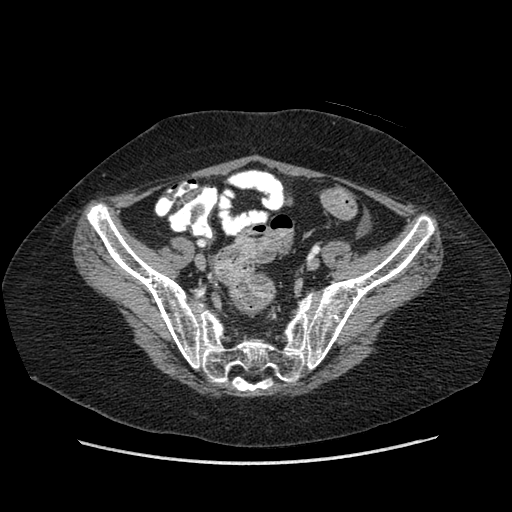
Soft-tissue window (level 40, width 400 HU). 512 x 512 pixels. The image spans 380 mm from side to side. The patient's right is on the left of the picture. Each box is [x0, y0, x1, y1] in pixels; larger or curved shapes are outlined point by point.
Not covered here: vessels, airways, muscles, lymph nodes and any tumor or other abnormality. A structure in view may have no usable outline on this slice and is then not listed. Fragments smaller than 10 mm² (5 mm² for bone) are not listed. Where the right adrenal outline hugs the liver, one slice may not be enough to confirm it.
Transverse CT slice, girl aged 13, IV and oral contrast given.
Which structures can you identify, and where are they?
[{"structure": "large bowel", "location": ["outline 189,176 198,178 203,182 209,182 217,190 217,202 208,219 214,236 213,241 206,237 196,237 189,230 175,231 164,218 157,217 153,212 153,207 160,194 172,183", "outline 281,212 289,214 294,222 291,252 288,256 276,257 257,269 274,283 275,298 259,315 245,315 233,306 229,289 216,281 210,256 217,249 232,244 243,227 266,224 273,215", "[319, 183, 358, 221]"]},
{"structure": "small bowel", "location": ["outline 252,168 260,168 269,172 281,183 284,189 283,201 278,208 268,209 262,204 262,195 260,193 252,189 241,189 231,202 229,215 232,217 260,209 267,213 267,217 262,222 251,221 244,223 235,233 228,235 218,218 218,198 222,183 228,175"]},
{"structure": "bone", "location": ["outline 100,204 131,250 183,291 184,301 198,325 197,355 200,362 208,348 203,339 202,313 211,314 220,324 222,329 218,339 224,348 234,349 244,342 259,342 281,352 289,342 286,330 299,312 302,301 309,295 311,301 304,312 308,328 329,286 362,276 379,265 421,217 431,221 433,230 401,270 370,288 358,300 316,365 308,366 305,346 301,350 302,363 293,380 278,377 270,365 249,371 241,363 233,363 225,372 225,380 220,382 212,381 200,363 197,367 191,365 178,347 147,286 110,255 88,218 90,210", "outline 237,377 252,385 264,381 266,381 266,384 270,383 270,385 268,385 265,388 257,387 253,390 240,390 233,383 233,381"]},
{"structure": "body surface (skin)", "location": ["outline 292,109 338,114 391,134 446,183 495,246 510,271 510,292 497,338 479,378 466,389 399,421 349,437 274,449 238,449 181,435 142,431 112,421 36,381 28,371 14,338 2,297 1,279 14,253 43,216 97,165 165,118 207,110 274,112"]}]